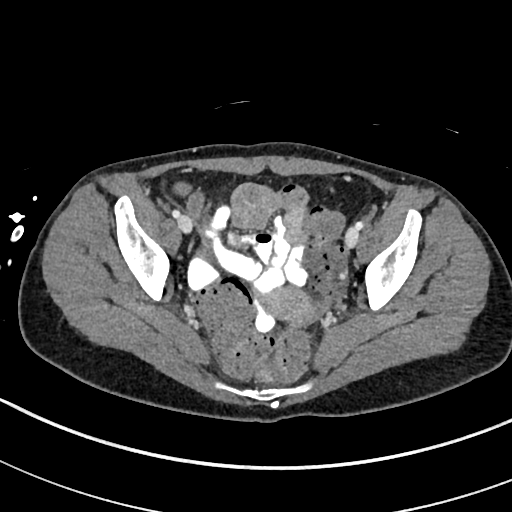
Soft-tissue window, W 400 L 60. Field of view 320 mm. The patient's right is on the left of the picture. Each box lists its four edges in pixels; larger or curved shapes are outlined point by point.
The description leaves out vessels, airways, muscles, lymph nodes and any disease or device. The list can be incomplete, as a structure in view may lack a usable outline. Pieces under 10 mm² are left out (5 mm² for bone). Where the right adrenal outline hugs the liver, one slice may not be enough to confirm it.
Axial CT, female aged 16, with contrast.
Anatomy:
[{"structure": "small intestine", "location": ["outline (175, 180) (188, 182) (195, 190) (204, 192) (212, 204) (226, 202) (233, 190) (245, 182) (276, 189) (297, 182) (308, 193) (309, 203) (302, 221) (309, 234) (302, 251) (302, 265) (308, 276) (304, 286) (279, 285) (267, 294) (265, 308) (277, 323) (273, 331) (263, 332) (256, 328) (254, 295) (248, 283) (236, 273) (222, 275) (196, 290) (189, 287) (188, 262) (201, 237) (184, 201) (172, 191)"]},
{"structure": "large intestine", "location": ["outline (229, 275) (238, 276) (251, 292) (256, 309) (253, 321) (255, 329) (264, 334) (278, 334) (272, 352) (272, 365) (280, 384) (278, 386) (235, 380) (221, 370) (213, 356) (195, 298) (199, 289)", "outline (315, 203) (322, 203) (333, 211) (341, 212) (346, 220) (341, 240) (347, 253) (347, 294) (341, 302) (327, 311) (321, 310) (307, 288) (309, 272) (303, 262) (304, 247) (311, 236) (304, 225) (304, 219) (310, 206)"]},
{"structure": "uterus and cervix", "location": ["outline (284, 286) (296, 286) (301, 288) (311, 297) (317, 311) (317, 316) (311, 323) (303, 326) (295, 326) (279, 319) (268, 310) (266, 303) (269, 294) (274, 289)"]},
{"structure": "rectum", "location": ["outline (289, 330) (303, 330) (307, 332) (311, 345) (311, 358) (300, 377) (291, 383) (286, 383) (278, 375) (274, 362) (274, 356) (279, 338) (282, 334)"]},
{"structure": "bones", "location": ["outline (124, 195) (129, 198) (133, 206) (139, 226) (164, 251) (169, 262) (168, 273) (161, 297) (158, 300) (152, 298) (140, 285) (126, 263) (118, 244) (114, 207)", "outline (216, 384) (234, 388) (241, 392) (245, 390) (256, 390) (260, 392) (262, 390) (268, 389) (289, 389) (297, 388) (304, 385) (308, 385) (309, 388) (305, 391) (279, 395) (270, 399) (258, 399) (248, 395) (235, 393) (221, 387) (217, 387)", "outline (410, 209) (417, 211) (421, 217) (417, 252) (413, 266) (399, 289) (380, 308) (373, 310) (368, 301) (365, 283) (366, 269) (371, 261) (400, 234)"]},
{"structure": "skin surface", "location": ["outline (258, 142) (298, 142) (326, 148) (426, 178) (456, 198) (483, 227) (510, 268) (510, 357) (482, 377) (416, 403) (350, 417) (300, 416) (275, 423) (252, 423) (199, 417) (117, 397) (63, 373) (28, 346) (18, 323) (18, 292) (24, 266) (45, 222) (83, 176) (107, 164) (139, 156) (208, 144) (247, 145)"]}]